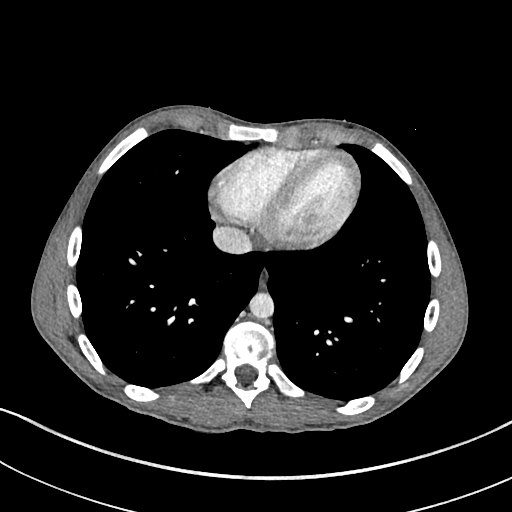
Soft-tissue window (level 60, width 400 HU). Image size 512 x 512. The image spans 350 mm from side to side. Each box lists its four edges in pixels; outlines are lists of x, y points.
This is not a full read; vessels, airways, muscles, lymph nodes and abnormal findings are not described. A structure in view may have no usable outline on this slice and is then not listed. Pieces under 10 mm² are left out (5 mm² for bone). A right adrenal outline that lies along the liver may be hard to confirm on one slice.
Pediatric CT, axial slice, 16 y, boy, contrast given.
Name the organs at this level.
Right lung, heart, spinal canal, esophagus and left lung.
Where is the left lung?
Outline (346, 144) (361, 146) (379, 157) (405, 183) (413, 196) (427, 242) (429, 299) (419, 341) (395, 377) (367, 395) (335, 399) (300, 387) (285, 373) (276, 351) (274, 300) (268, 290) (269, 275) (265, 267) (259, 269) (258, 256) (267, 252) (313, 250) (340, 231) (356, 207) (362, 189) (360, 168) (353, 155) (344, 148) with a hole (345, 315) (354, 320) (346, 323) (343, 320).
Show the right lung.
Outline (164, 130) (184, 130) (227, 142) (240, 142) (246, 148) (213, 175) (207, 184) (205, 199) (209, 219) (214, 224) (211, 241) (215, 247) (233, 256) (255, 252) (253, 262) (259, 276) (255, 292) (227, 328) (217, 355) (204, 371) (184, 381) (147, 387) (131, 383) (108, 368) (88, 338) (78, 289) (78, 259) (82, 249) (84, 218) (100, 181) (131, 148) with a hole (128, 257) (132, 257) (138, 264) (133, 266) (128, 262) with a hole (191, 297) (196, 299) (196, 306) (187, 305) with a hole (174, 313) (176, 319) (166, 326) (165, 320).
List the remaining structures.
- Heart: outline (264, 144) (289, 148) (341, 148) (355, 160) (360, 172) (355, 205) (336, 233) (317, 247) (233, 254) (221, 250) (214, 243) (212, 233) (216, 222) (210, 216) (207, 201) (211, 180) (235, 160)
- Spinal canal: outline (244, 364) (250, 365) (255, 369) (256, 376) (254, 380) (250, 383) (239, 382) (236, 378) (237, 368)
- Esophagus: outline (264, 266) (268, 274) (268, 279) (266, 283) (268, 292) (257, 291) (259, 276)
- Bones: outline (77, 227) (79, 228) (81, 233) (79, 254) (76, 261) (72, 265) (70, 265) (67, 260) (67, 248) (70, 236); outline (70, 285) (76, 288) (81, 302) (81, 311) (76, 317) (72, 314) (67, 300) (67, 288); outline (81, 335) (86, 337) (97, 354) (101, 362) (101, 366) (104, 372) (103, 373) (99, 372) (92, 365) (82, 351) (78, 341) (78, 338); outline (140, 128) (143, 128) (147, 134) (125, 151) (104, 171) (100, 172) (99, 169) (110, 152) (122, 140); outline (129, 385) (147, 388) (155, 394) (157, 394) (158, 396) (155, 399) (149, 401) (138, 401) (132, 399) (126, 394) (124, 390); outline (243, 322) (259, 324) (268, 331) (273, 341) (270, 356) (265, 365) (265, 376) (269, 382) (267, 387) (253, 398) (249, 407) (246, 407) (222, 378) (227, 371) (226, 366) (207, 381) (192, 382) (217, 360) (221, 359) (227, 363) (224, 350) (225, 337) (231, 328) with a hole (242, 363) (249, 363) (258, 369) (258, 377) (253, 384) (257, 388) (254, 390) (243, 390) (234, 385) (236, 382) (234, 368); outline (231, 125) (239, 127) (242, 126) (247, 128) (259, 128) (264, 130) (273, 129) (276, 132) (276, 138) (273, 141) (266, 140) (262, 137) (256, 139) (230, 138) (229, 131); outline (272, 364) (277, 366) (288, 380) (299, 388) (303, 392) (303, 394) (300, 396) (291, 396) (282, 391) (274, 378) (268, 372) (268, 367); outline (365, 397) (373, 398) (374, 402) (370, 407) (362, 412) (356, 414) (344, 414) (338, 411) (337, 409) (345, 406) (351, 400); outline (376, 144) (382, 145) (406, 169) (411, 179) (410, 183) (406, 182) (385, 160) (372, 150); outline (419, 348) (422, 348) (423, 350) (421, 359) (409, 376) (405, 380) (400, 382) (400, 376) (403, 367) (416, 350); outline (432, 300) (437, 301) (439, 305) (439, 313) (434, 327) (429, 331) (424, 326) (424, 317) (428, 305); outline (431, 241) (436, 245) (440, 256) (441, 266) (440, 271) (436, 276) (432, 274) (428, 264) (428, 245)
- Skin surface: outline (182, 104) (210, 108) (248, 122) (288, 122) (308, 118) (352, 122) (382, 136) (417, 172) (439, 209) (461, 262) (467, 291) (467, 325) (463, 340) (451, 360) (400, 406) (368, 423) (334, 431) (280, 433) (238, 429) (217, 435) (201, 433) (135, 413) (100, 395) (75, 374) (42, 337) (32, 316) (32, 287) (48, 237) (74, 189) (101, 150) (127, 124) (153, 110)